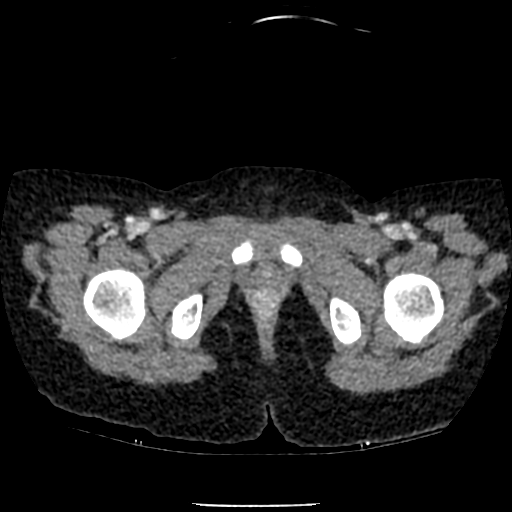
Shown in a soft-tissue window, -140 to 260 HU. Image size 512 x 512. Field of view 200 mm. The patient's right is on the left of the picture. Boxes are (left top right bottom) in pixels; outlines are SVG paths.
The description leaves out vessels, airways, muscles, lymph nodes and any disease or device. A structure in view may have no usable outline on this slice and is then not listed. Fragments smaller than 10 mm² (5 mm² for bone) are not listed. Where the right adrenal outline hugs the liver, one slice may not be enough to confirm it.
Axial CT, female under 2 years old, contrast-enhanced.
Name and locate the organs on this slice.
- Rectum: (251 289 279 317)
- Right proximal femur: outline M112 270L133 272L142 282L145 315L138 328L125 337L113 336L98 325L89 316L83 304V296L90 280L97 274Z
- Left proximal femur: outline M399 274H418L431 279L436 284L443 302L444 310L440 320L418 342L402 338L390 327L384 315V288L393 277Z
- Other bones: (171 294 202 339); (232 242 252 263); (280 244 302 266); (330 298 361 343)
- Skin surface: outline M255 165L324 172L370 195L463 178L489 180L501 191L510 205L506 209L511 239L507 299L510 307L477 382L457 412L440 429L410 441L376 446L303 447L273 434L233 445H207L165 439L71 413L53 403L37 386L1 307L4 299L0 239L5 209L1 205L14 181L31 169L59 168L171 186L230 168Z